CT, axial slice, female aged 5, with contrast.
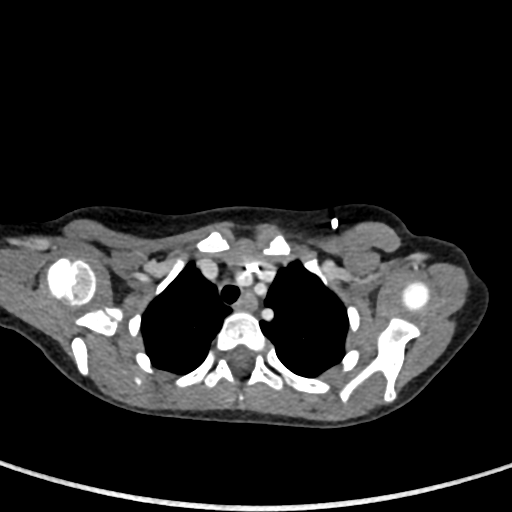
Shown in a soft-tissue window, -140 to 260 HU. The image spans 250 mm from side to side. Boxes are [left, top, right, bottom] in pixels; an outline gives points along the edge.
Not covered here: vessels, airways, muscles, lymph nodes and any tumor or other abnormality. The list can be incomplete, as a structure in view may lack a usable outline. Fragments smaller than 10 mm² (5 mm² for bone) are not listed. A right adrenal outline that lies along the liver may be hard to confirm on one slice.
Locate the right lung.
Outline 190,263 215,287 219,300 228,311 211,338 203,360 190,371 178,373 152,362 142,333 142,317.
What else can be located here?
- Spinal canal: [228, 345, 253, 377]
- Esophagus: [237, 294, 257, 312]
- Left lung: outline 293,262 298,262 316,276 338,299 347,316 343,356 312,377 289,369 280,360 275,345 261,327 262,322 270,322 275,315 265,302 268,291 279,270
- Bones: [48, 259, 94, 302]; [72, 338, 87, 372]; [77, 308, 121, 335]; [129, 316, 139, 334]; [137, 354, 149, 371]; outline 178,261 182,263 182,267 177,274 160,291 158,291 157,289 159,285 167,277 174,265; outline 210,355 213,358 213,360 208,370 211,373 213,372 216,369 219,362 224,361 231,373 231,379 222,377 211,386 208,385 202,379 185,386 181,386 178,384 179,379 198,368; [198, 232, 227, 251]; [218, 313, 263, 349]; outline 259,357 263,360 265,366 281,380 280,387 275,388 263,381 257,381 253,383 250,381 256,364 256,360; [265, 236, 289, 254]; outline 270,351 273,351 278,360 293,374 304,378 318,380 324,383 327,386 327,389 321,393 311,393 297,389 286,380 281,372 269,363 267,358; [306, 260, 320, 274]; outline 395,318 413,325 418,330 418,334 408,340 404,346 403,361 393,385 395,394 393,398 389,400 385,398 387,380 380,370 376,370 363,379 346,399 343,399 341,392 344,388 377,357 378,339; [343, 351, 357, 370]; [348, 308, 359, 329]; [404, 284, 427, 309]
- Skin surface: outline 341,204 368,204 383,208 414,231 455,245 467,257 487,290 484,315 464,345 414,398 377,419 339,428 303,428 137,413 88,393 68,379 29,341 1,328 1,222 46,220 90,206 186,213 228,206 312,209